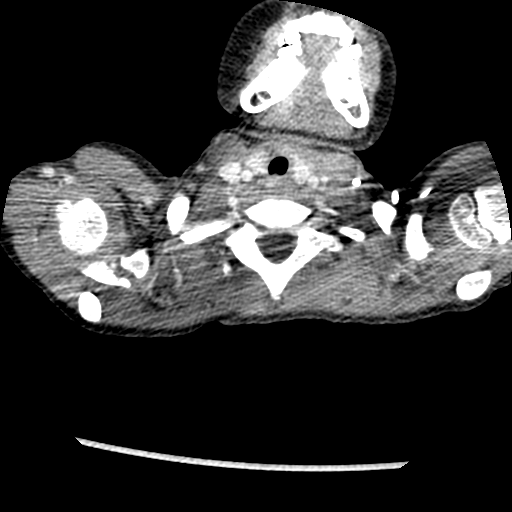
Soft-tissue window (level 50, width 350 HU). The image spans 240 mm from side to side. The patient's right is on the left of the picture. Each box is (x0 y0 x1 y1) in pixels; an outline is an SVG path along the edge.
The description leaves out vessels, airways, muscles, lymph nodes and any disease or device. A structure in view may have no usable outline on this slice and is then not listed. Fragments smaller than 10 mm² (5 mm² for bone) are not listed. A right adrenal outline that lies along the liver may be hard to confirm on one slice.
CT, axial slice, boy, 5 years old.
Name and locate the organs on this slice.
- Vertebral canal: outline M271 230L286 231L289 233L293 241L291 251L284 259L280 261L270 260L264 255L260 247L261 237L263 234Z
- Esophagus: (265 175 292 193)
- Bone: outline M84 198H89L103 212L107 228L105 231L106 235L94 250L79 253L76 249H71L62 242V237L59 233L61 222L57 215L59 213L57 206L63 204V200H68L73 205Z; outline M83 292L91 293L99 301L101 312L99 319L96 321L85 318L79 310V295Z; outline M102 261L109 269L112 270V273L118 279L125 278L129 282V286L126 287L123 285L107 284L86 275L82 271L90 264Z; outline M140 250H143L147 256L148 266L146 272L141 277H137L131 270L125 268L121 264V258L123 256L129 257Z; outline M180 195L188 200V210L182 226L179 228L177 232L173 233L170 229L167 219V210L172 201Z; outline M215 221L228 222L230 225L217 233L206 236L192 243H185L180 237L183 233L189 231L196 226Z; (224 265 228 271); outline M246 223L251 224L261 233L254 241L262 256L273 264L282 263L292 254L297 245L298 234L296 231L304 226L331 236L340 248L331 250L323 247L291 276L277 295L278 297L274 298L262 277L243 263L226 243L232 233Z; outline M316 12L340 17L352 33L351 43L361 48L362 54L354 61L369 110L368 121L362 127L350 124L325 93L323 73L341 47L336 41L338 37L325 33H298L302 52L296 57L304 72L283 98L259 112H248L240 103L242 91L278 57V40L285 31L283 25L288 20Z; outline M270 198H273L275 200H289L309 209L310 211L300 222L293 224L290 227H269L250 218L245 212L248 208Z; (340 227 363 241); outline M380 201L390 205L395 210V214L389 225L388 234L382 229L373 216L372 206L376 202Z; outline M414 214H417L421 217L422 235L428 246L432 249L428 251L426 255L421 259H415L411 257L406 247V229L410 218Z; outline M495 186L503 194L509 228L508 239L500 244L494 238L486 249L471 247L456 234L453 228L450 218L452 201L460 194L474 200L476 198L475 193L479 189Z; outline M480 271H488L490 273V281L487 287L476 297L470 299L461 298L456 291L458 281L468 274Z
- Body surface (skin): outline M259 0L305 1L355 20L386 40L396 65L395 96L387 124L366 155L368 168L382 182H403L436 156L461 144L475 143L487 151L510 207L509 285L471 309L402 324L293 320L253 325H209L178 336L132 338L105 335L78 325L1 251V208L15 178L34 164L61 158L94 142L120 144L167 171L180 170L192 162L225 123L216 86L220 58L234 25L252 2Z